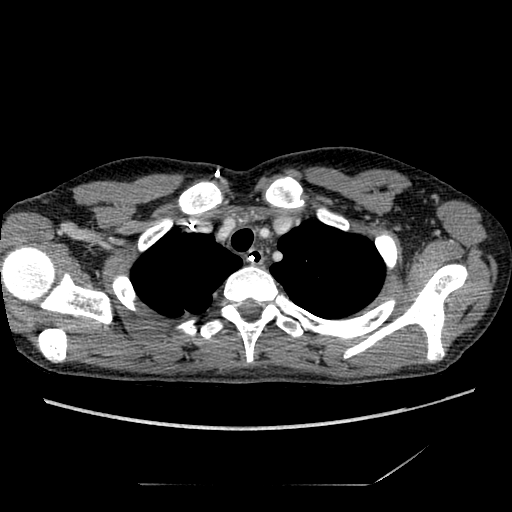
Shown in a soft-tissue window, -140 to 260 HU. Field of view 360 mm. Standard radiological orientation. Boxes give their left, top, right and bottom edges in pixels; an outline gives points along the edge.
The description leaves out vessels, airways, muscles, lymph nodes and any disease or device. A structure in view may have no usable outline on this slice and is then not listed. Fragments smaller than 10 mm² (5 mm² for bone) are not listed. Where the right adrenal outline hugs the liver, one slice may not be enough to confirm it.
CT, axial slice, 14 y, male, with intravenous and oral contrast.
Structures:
| Organ or tissue | Where |
|---|---|
| Right lung | outline (173, 230) (178, 230) (180, 234) (209, 234) (231, 256) (241, 261) (211, 292) (210, 303) (198, 313) (184, 307) (178, 315) (161, 313) (137, 293) (132, 282) (134, 265) (146, 251) |
| Spinal canal | left=240, top=299, right=260, bottom=317 |
| Esophagus | left=244, top=248, right=263, bottom=265 |
| Left lung | outline (309, 220) (366, 238) (383, 263) (385, 271) (379, 290) (368, 303) (352, 313) (321, 317) (305, 309) (291, 299) (270, 270) (273, 264) (284, 258) (278, 241) |
| Bones | outline (24, 247) (35, 248) (44, 253) (52, 263) (54, 276) (49, 285) (50, 292) (60, 284) (65, 274) (77, 286) (102, 292) (109, 300) (110, 322) (104, 323) (86, 316) (49, 310) (41, 306) (44, 297) (22, 299) (7, 290) (3, 281) (3, 263) (12, 252); left=38, top=328, right=66, bottom=360; left=112, top=276, right=134, bottom=309; outline (161, 218) (170, 220) (172, 223) (171, 226) (149, 246) (143, 250) (140, 250) (138, 247) (138, 241) (144, 232) (142, 228) (149, 222); left=179, top=182, right=221, bottom=214; left=179, top=320, right=195, bottom=334; left=200, top=320, right=223, bottom=338; outline (249, 267) (268, 274) (277, 295) (324, 320) (342, 321) (356, 318) (390, 300) (394, 302) (393, 308) (376, 328) (351, 338) (321, 334) (302, 326) (302, 333) (291, 337) (276, 323) (278, 317) (275, 315) (263, 326) (254, 344) (253, 359) (249, 362) (240, 331) (222, 314) (222, 308) (238, 304) (234, 307) (247, 323) (258, 321) (266, 306) (271, 303) (282, 315) (285, 314) (275, 298) (259, 302) (247, 297) (240, 303) (224, 295) (228, 279) (234, 273); left=266, top=177, right=303, bottom=208; outline (321, 209) (324, 209) (331, 214) (346, 220) (349, 224) (348, 228) (342, 229) (321, 220) (318, 216) (318, 211); outline (452, 264) (463, 266) (467, 275) (463, 284) (451, 291) (443, 302) (444, 320) (440, 333) (443, 355) (438, 354) (436, 359) (430, 360) (427, 357) (426, 332) (418, 323) (409, 323) (385, 335) (364, 350) (344, 357) (349, 348) (402, 316) (414, 303) (419, 292) (430, 278) (440, 268); left=375, top=235, right=397, bottom=267 |
| Skin surface | outline (332, 146) (376, 152) (431, 174) (476, 201) (510, 237) (510, 286) (488, 327) (448, 369) (422, 379) (351, 387) (281, 381) (247, 384) (120, 383) (57, 375) (36, 367) (22, 355) (10, 326) (0, 282) (1, 219) (13, 205) (92, 168) (124, 158) (155, 156) (245, 169) (277, 156) |